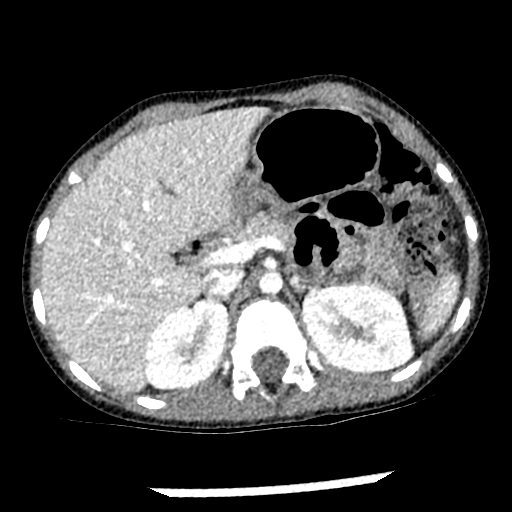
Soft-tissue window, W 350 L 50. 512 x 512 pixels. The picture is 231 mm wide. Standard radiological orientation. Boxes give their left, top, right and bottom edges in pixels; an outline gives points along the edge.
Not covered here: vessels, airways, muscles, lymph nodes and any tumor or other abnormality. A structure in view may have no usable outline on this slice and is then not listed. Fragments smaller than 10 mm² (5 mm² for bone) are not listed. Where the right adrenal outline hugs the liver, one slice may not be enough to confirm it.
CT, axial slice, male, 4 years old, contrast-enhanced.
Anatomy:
[{"structure": "spinal canal", "location": ["left=250, top=346, right=289, bottom=382"]},
{"structure": "liver", "location": ["outline (246, 107) (266, 107) (271, 112) (253, 131) (247, 159) (230, 184) (229, 212) (225, 222) (198, 231) (169, 252) (175, 265) (198, 278) (199, 295) (191, 303) (172, 309) (152, 326) (143, 345) (145, 384) (135, 392) (121, 391) (80, 365) (60, 345) (51, 330) (43, 294) (42, 262) (54, 214) (60, 203) (127, 137) (168, 122)"]},
{"structure": "spleen", "location": ["outline (450, 271) (456, 271) (460, 275) (459, 295) (449, 317) (440, 330) (432, 338) (422, 341) (420, 339) (420, 326) (426, 309) (437, 291) (443, 277)"]},
{"structure": "stomach", "location": ["outline (308, 103) (341, 106) (363, 116) (372, 125) (378, 139) (377, 164) (363, 183) (295, 205) (279, 206) (270, 201) (259, 186) (251, 159) (253, 143) (261, 126) (273, 114)"]},
{"structure": "pancreas", "location": ["left=239, top=211, right=288, bottom=240"]},
{"structure": "duodenum", "location": ["outline (245, 169) (253, 173) (258, 189) (266, 200) (265, 204) (242, 225) (228, 242) (191, 263) (174, 261) (171, 252) (176, 246) (205, 230) (221, 227) (228, 221) (231, 212) (232, 183)"]},
{"structure": "small intestine", "location": ["outline (355, 188) (371, 189) (389, 219) (397, 242) (404, 292) (395, 293) (367, 282) (296, 289) (286, 266) (289, 226) (273, 217) (268, 207) (288, 209)"]},
{"structure": "large intestine", "location": ["outline (377, 119) (386, 123) (429, 164) (434, 178) (446, 193) (453, 223) (449, 233) (449, 267) (417, 325) (396, 230) (375, 184) (381, 155) (380, 139) (374, 124)"]},
{"structure": "right kidney", "location": ["outline (203, 299) (218, 301) (227, 312) (226, 339) (217, 366) (207, 378) (190, 387) (162, 389) (151, 385) (145, 371) (145, 349) (151, 332) (168, 314) (189, 308)"]},
{"structure": "left kidney", "location": ["outline (342, 285) (377, 286) (395, 297) (403, 312) (413, 348) (413, 354) (407, 361) (391, 369) (363, 372) (339, 367) (324, 357) (304, 322) (303, 301) (314, 290)"]},
{"structure": "skeleton", "location": ["left=33, top=289, right=45, bottom=323", "left=36, top=218, right=49, bottom=243", "left=69, top=172, right=80, bottom=183", "left=69, top=361, right=100, bottom=390", "left=137, top=397, right=164, bottom=409", "outline (260, 300) (279, 302) (291, 313) (297, 329) (305, 340) (304, 360) (314, 383) (309, 390) (303, 390) (296, 382) (283, 381) (290, 360) (287, 353) (275, 345) (264, 345) (253, 353) (250, 359) (250, 366) (259, 383) (248, 387) (241, 399) (234, 395) (234, 364) (231, 351) (236, 343) (237, 323) (243, 310)", "left=308, top=351, right=321, bottom=369", "left=392, top=361, right=420, bottom=381", "left=436, top=164, right=452, bottom=182", "left=453, top=298, right=470, bottom=330", "left=465, top=216, right=477, bottom=240"]},
{"structure": "outer skin contour", "location": ["outline (324, 74) (357, 79) (390, 98) (439, 142) (466, 179) (485, 223) (489, 274) (479, 319) (463, 348) (428, 385) (400, 403) (362, 413) (291, 424) (243, 429) (175, 429) (119, 419) (83, 401) (61, 381) (41, 354) (28, 326) (22, 298) (22, 261) (28, 228) (38, 204) (60, 169) (104, 125) (130, 106) (151, 96) (188, 90) (237, 88)"]}]